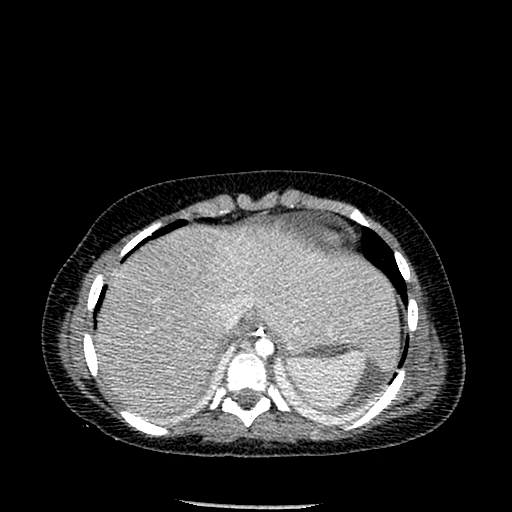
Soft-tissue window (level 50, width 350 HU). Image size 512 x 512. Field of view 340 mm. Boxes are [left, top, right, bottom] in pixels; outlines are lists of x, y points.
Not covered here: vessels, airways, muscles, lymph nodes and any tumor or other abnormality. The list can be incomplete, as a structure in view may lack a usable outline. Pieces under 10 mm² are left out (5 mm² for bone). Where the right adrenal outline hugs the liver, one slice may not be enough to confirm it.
Pediatric CT, axial slice, girl, 10 years old, IV contrast given.
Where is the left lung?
Outline 365,228 368,228 374,232 390,249 395,264 397,266 397,270 405,284 405,290 403,292 399,292 390,278 364,254 362,249 362,242 364,235 363,230.
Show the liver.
Outline 264,223 276,224 299,246 313,254 356,256 384,277 393,293 399,320 399,351 392,370 384,373 361,348 351,344 325,344 291,352 263,319 249,316 240,319 227,333 203,388 189,405 164,417 143,416 125,407 104,381 95,341 102,302 121,265 142,246 185,226 237,228.
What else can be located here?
Right lung: [156, 221, 181, 234]
Spinal canal: [235, 389, 257, 406]
Esophagus: [249, 321, 268, 338]
Heart: [286, 210, 356, 254]
Spleen: outline 350,350 359,350 365,356 363,371 353,391 341,405 333,409 324,410 314,406 295,385 286,367 287,361 296,357 334,356
Bones: [83, 334, 97, 374]; outline 98,276 101,277 102,285 96,302 90,308 87,304 88,296 91,286 96,277; outline 155,224 159,225 128,251 122,254 122,250 128,242 140,232; outline 124,412 129,412 131,414 136,415 147,422 163,428 166,431 165,433 160,435 146,433 131,425 123,416 122,414; [211, 388, 225, 408]; outline 263,397 269,400 268,408 265,411 258,414 248,426 245,425 241,419 235,414 224,411 222,408 224,400 226,398 229,398 242,410 249,411; [228, 354, 263, 390]; [268, 387, 285, 410]; [350, 210, 367, 225]; outline 402,373 404,378 394,398 369,420 361,425 353,427 356,421 365,416 380,400 396,378; outline 397,252 402,256 409,268 409,277 407,279 402,275 398,267 395,256; [407, 300, 418, 329]
Skin surface: outline 252,170 306,170 360,180 392,196 422,226 437,251 453,293 465,356 461,395 451,414 438,427 401,445 344,455 263,459 192,457 157,453 122,443 79,417 61,399 44,363 42,317 56,274 95,220 123,196 152,184 190,176